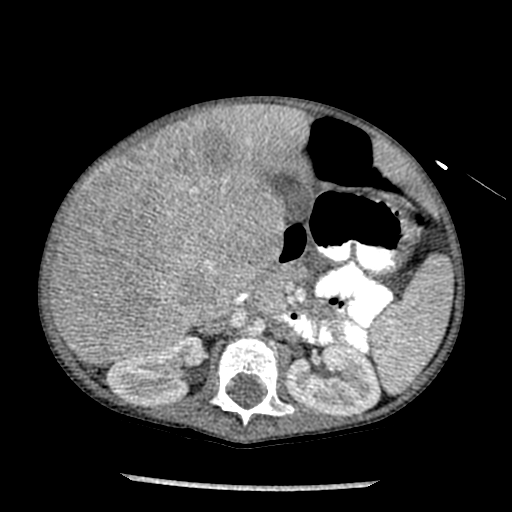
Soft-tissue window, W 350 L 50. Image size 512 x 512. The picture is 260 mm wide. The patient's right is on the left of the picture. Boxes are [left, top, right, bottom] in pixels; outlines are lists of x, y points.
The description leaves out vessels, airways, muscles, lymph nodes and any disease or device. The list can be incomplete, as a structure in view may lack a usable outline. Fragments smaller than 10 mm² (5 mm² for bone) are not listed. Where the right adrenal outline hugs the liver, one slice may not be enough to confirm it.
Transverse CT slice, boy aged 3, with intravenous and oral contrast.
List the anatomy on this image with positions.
- Liver: outline 246,104 279,104 315,115 309,124 303,148 314,179 306,179 288,169 278,169 268,178 269,191 282,208 283,224 258,262 254,282 233,297 223,323 214,331 205,333 191,327 180,338 153,351 127,354 102,363 82,358 59,332 52,315 51,299 54,256 77,196 110,159 164,126 197,112; outline 373,136 379,136 391,142 415,163 426,179 433,194 437,212 436,220 409,193 376,166 372,159 371,151 371,139
- Right kidney: outline 188,336 197,336 201,339 205,347 205,357 183,378 188,389 179,401 161,406 139,406 125,401 112,391 106,374 116,361 128,356 152,354
- Spinal canal: [229, 374, 268, 408]
- Duodenum: [231, 291, 249, 313]; outline 294,222 301,222 305,226 307,237 305,254 302,258 293,263 283,265 266,274 263,274 263,271 278,249 284,228
- Pancreas: outline 284,267 298,268 301,273 295,280 281,288 263,306 254,307 251,304 251,301 258,285 270,273
- Small intestine: outline 351,262 370,278 389,287 394,295 365,329 366,352 346,343 315,343 287,337 259,315 261,310 285,293 311,286 329,270
- Gallbladder: [270, 172, 306, 220]
- Left kidney: outline 332,345 352,348 369,362 380,390 379,398 372,406 350,415 331,415 306,407 289,393 286,387 289,366 298,358 314,361 319,353
- Stomach: outline 324,188 370,192 399,212 405,225 407,243 402,260 395,269 374,274 354,259 333,263 317,252 308,235 307,211 313,196
- Large intestine: outline 323,116 357,126 367,134 371,166 383,179 398,186 396,192 367,186 339,185 321,178 316,173 310,158 309,141 315,120
- Spleen: outline 435,251 448,256 452,265 454,295 449,321 439,345 421,371 401,391 388,394 382,389 372,359 368,328 385,308 402,297 422,261
- Skeleton: outline 242,339 255,339 262,342 273,352 277,372 275,394 280,402 292,407 291,413 274,415 254,412 245,423 238,412 224,410 220,405 213,402 220,390 219,371 222,356 231,344 with a hole 238,371 256,373 267,386 267,395 263,401 250,410 241,408 224,392 224,386
- Outer skin contour: outline 245,95 310,100 387,134 426,171 451,216 464,274 459,331 449,356 434,379 413,400 385,419 341,431 274,441 225,441 143,421 104,407 69,378 46,341 37,298 40,261 56,211 79,175 113,144 162,114 201,101